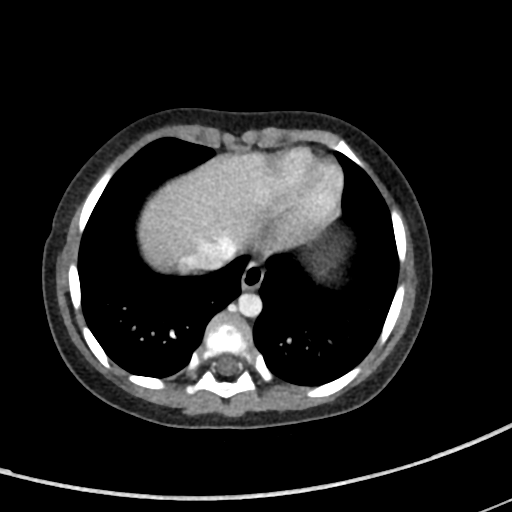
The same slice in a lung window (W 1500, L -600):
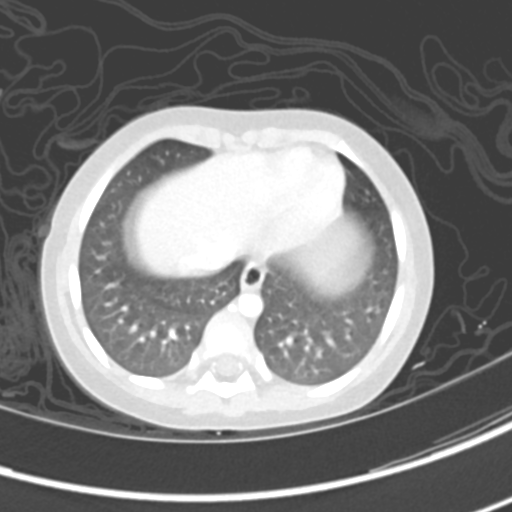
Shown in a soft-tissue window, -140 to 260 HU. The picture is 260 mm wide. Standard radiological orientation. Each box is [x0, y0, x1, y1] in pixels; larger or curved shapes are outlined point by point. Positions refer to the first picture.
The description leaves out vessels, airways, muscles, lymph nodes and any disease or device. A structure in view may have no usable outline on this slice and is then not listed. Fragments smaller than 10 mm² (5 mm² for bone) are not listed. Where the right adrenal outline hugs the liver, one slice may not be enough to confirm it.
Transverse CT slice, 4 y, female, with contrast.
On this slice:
Right lung at outline 162,138 204,146 212,151 212,155 162,178 140,194 125,221 125,243 129,255 150,273 172,278 208,276 238,259 244,260 245,264 239,277 239,293 210,317 189,360 173,373 154,377 133,373 119,365 92,332 82,308 78,256 86,225 108,183 143,148 with a hole 171,327 176,330 178,338 162,345 161,341 167,338; 47.9 cm². Liver at outline 256,151 265,155 267,212 300,227 324,228 333,224 348,227 356,242 350,258 319,282 309,276 293,255 255,244 243,248 230,243 200,246 195,253 179,258 189,268 187,274 152,267 142,255 137,236 138,220 150,198 172,180 219,155; 37.4 cm². Spinal canal: [216, 356, 238, 375]. Esophagus: outline 252,262 262,265 264,267 264,272 261,282 257,289 254,291 245,291 242,288 241,281 247,266; 1.4 cm². The left lung is at outline 337,153 366,173 387,206 397,252 397,281 381,330 366,355 335,379 318,385 301,385 286,381 269,369 254,342 253,329 262,311 260,288 271,260 284,259 293,263 324,292 343,290 359,274 358,265 349,264 344,259 344,254 348,250 357,250 360,242 358,234 344,217 344,171; 43.1 cm². Heart: outline 302,146 330,156 341,171 340,211 334,220 325,225 293,223 267,208 268,155; 13.3 cm². Bones at [68, 265, 80, 307]; outline 107,173 110,174 107,182 81,230 79,226 79,219 85,201 98,182; [83, 328, 108, 367]; [130, 376, 162, 389]; outline 207,372 209,372 218,383 235,383 246,372 249,375 254,388 245,391 240,391 228,397 218,395 206,389 197,389 189,393 187,390 188,387 193,387; [190, 353, 198, 367]; outline 224,324 232,326 239,332 242,340 245,343 245,347 237,352 221,351 204,357 204,354 208,350 208,335 210,332 215,331 219,326; [256, 355, 270, 379]; outline 355,369 359,370 355,376 337,391 326,396 313,397 308,395 309,392 316,388 332,382; outline 341,141 348,147 357,158 359,163 334,147; outline 400,287 403,288 403,298 400,311 389,334 382,341 382,333 386,318 396,292; outline 394,212 400,218 405,234 406,245 403,259 400,258 394,234 394,226 392,219 392,214. Skin surface at outline 173,108 302,110 334,116 375,141 407,180 429,236 431,291 423,322 409,353 385,387 364,405 322,420 267,429 178,429 145,421 103,402 87,390 64,363 48,326 41,285 43,251 56,208 80,168 112,136 144,116.